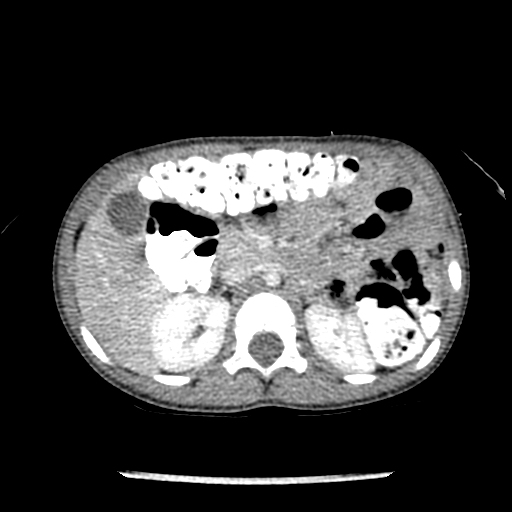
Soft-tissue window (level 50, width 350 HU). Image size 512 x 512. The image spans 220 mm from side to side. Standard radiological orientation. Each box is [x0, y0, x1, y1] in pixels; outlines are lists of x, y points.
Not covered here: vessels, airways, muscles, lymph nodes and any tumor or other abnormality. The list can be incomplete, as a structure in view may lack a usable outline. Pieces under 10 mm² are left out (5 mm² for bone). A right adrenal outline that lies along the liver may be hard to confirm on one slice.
Transverse CT slice, male under 2 years old, IV contrast given.
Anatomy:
- Liver: outline 140,168 145,171 139,180 132,187 116,191 106,198 103,212 118,236 141,244 145,266 170,291 157,308 150,327 151,355 159,367 159,372 152,375 128,369 110,357 84,321 75,285 77,247 90,217 117,180; about 18.7 cm² on this slice
- Gallbladder: [105, 190, 146, 237]; about 2.9 cm² on this slice
- Large intestine: outline 260,148 278,148 285,152 303,150 310,155 321,150 333,156 337,153 380,155 401,166 423,187 433,206 441,237 424,245 421,252 427,262 445,264 443,321 431,341 414,358 396,367 376,363 353,306 359,271 348,246 346,209 332,197 311,197 303,203 273,200 255,204 249,213 227,214 223,219 221,274 217,286 210,292 174,292 148,267 143,244 139,240 146,222 148,202 136,189 147,168 164,160 191,155 217,163 225,154 246,152 251,155; about 60.6 cm² on this slice
- Right kidney: outline 181,293 223,297 229,306 225,335 220,350 210,360 189,369 166,371 158,365 154,357 152,326 159,308; about 9.2 cm² on this slice
- Duodenum: outline 228,237 237,237 249,246 259,250 270,251 286,248 298,250 307,254 311,258 312,263 310,266 300,269 287,268 278,261 265,261 251,265 229,267 223,262 222,245 223,241; about 3.2 cm² on this slice
- Small intestine: outline 312,198 330,198 344,209 345,242 357,270 351,292 351,313 317,301 304,305 289,285 285,269 298,271 313,265 306,244 254,230 225,235 226,217 248,215 255,206 275,201 301,205; [423, 240, 446, 263]; about 14.4 cm² on this slice
- Spinal canal: [251, 333, 281, 362]
- Left kidney: outline 312,304 320,304 347,314 356,320 375,364 373,371 367,373 341,371 327,362 316,351 309,338 304,320 304,312; about 6.0 cm² on this slice
- Skeleton: [82, 326, 108, 361]; [154, 375, 189, 385]; outline 260,293 280,297 293,314 293,325 296,330 295,342 298,344 296,349 306,361 303,371 298,372 286,365 273,369 266,375 257,368 245,366 230,373 223,365 236,351 234,329 237,313 248,298 with a hole 263,329 276,332 284,345 282,354 266,369 262,368 247,350 251,337; [344, 374, 375, 384]; [416, 338, 439, 368]; [448, 261, 460, 290]
- Outer skin contour: outline 330,134 380,136 413,147 434,166 453,200 467,246 469,291 456,337 434,371 399,395 352,411 321,413 261,408 225,416 185,415 169,411 136,399 101,377 70,338 58,312 52,279 58,230 70,202 84,182 99,167 120,154 169,140 200,136